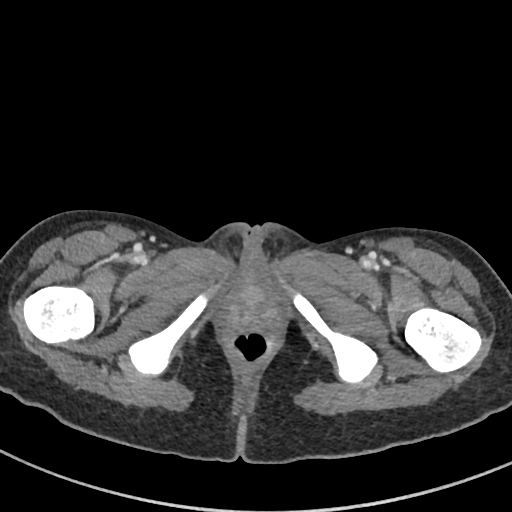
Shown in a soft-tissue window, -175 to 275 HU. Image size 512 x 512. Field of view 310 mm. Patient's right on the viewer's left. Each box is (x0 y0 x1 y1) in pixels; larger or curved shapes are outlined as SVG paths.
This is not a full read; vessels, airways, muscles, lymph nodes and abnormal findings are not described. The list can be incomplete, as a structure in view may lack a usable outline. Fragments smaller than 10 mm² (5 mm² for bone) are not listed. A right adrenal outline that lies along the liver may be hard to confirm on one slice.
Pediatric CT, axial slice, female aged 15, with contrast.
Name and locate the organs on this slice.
Right proximal femur: outline M47 287L75 288L84 292L93 302V328L82 337L58 342H46L38 338L26 323L24 304L29 296Z
Rectum: (229 329 271 366)
Left proximal femur: outline M422 309L436 310L452 316L476 331L479 337V346L466 363L450 371H438L407 342L405 329L408 319L413 313Z
Other bones: outline M201 295L206 299L205 306L174 344L166 366L156 374H145L138 371L132 363L129 354L130 347L164 330Z; outline M298 294L310 303L324 323L333 332L354 338L364 343L374 352L377 360L370 372L360 381L349 382L340 376L332 344L296 307L294 298Z
Skin surface: outline M72 210L130 214L192 239L204 238L231 223H277L317 241L388 227L421 228L451 235L476 251L510 287V407L461 431L377 453L272 465L188 459L121 445L78 431L0 390L1 254L39 222Z